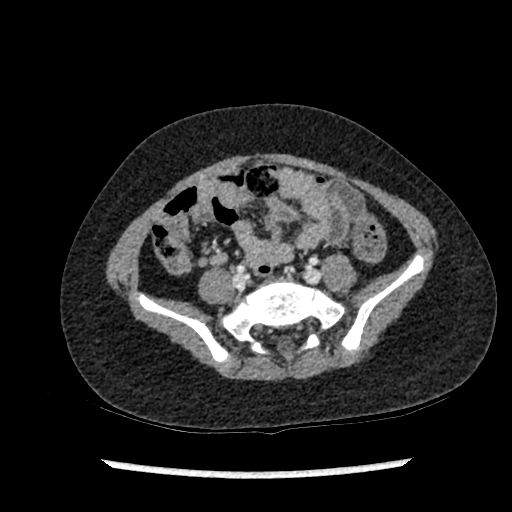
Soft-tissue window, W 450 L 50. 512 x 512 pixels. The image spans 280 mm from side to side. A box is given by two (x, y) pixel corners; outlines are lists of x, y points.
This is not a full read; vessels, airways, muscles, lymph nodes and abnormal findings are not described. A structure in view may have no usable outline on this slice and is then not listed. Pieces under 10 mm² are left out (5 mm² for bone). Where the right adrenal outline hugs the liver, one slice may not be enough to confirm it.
CT, axial slice, 4-year-old boy, IV contrast given.
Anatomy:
| Structure | Location |
|---|---|
| Small intestine | outline (260, 161) (344, 179) (360, 190) (365, 197) (365, 209) (349, 226) (348, 247) (296, 249) (292, 261) (277, 265) (271, 274) (259, 277) (247, 266) (244, 251) (229, 227) (212, 221) (194, 225) (190, 217) (189, 245) (164, 222) (153, 218) (184, 187) (228, 168) |
| Large intestine | (150, 221)-(192, 276); (350, 212)-(387, 263) |
| Bones | outline (141, 294) (159, 306) (177, 314) (200, 321) (209, 330) (214, 340) (227, 352) (228, 356) (223, 361) (217, 361) (214, 359) (206, 343) (193, 328) (186, 323) (170, 316) (145, 309) (138, 299); outline (276, 282) (291, 282) (297, 286) (318, 291) (339, 304) (343, 308) (343, 313) (326, 328) (322, 327) (322, 322) (314, 315) (294, 323) (277, 326) (254, 323) (248, 333) (264, 352) (255, 351) (252, 348) (254, 343) (238, 339) (224, 326) (223, 319) (242, 302) (245, 303) (247, 296) (263, 286); (305, 334)-(318, 348); outline (417, 255) (423, 258) (423, 268) (394, 288) (372, 308) (363, 326) (359, 345) (357, 348) (349, 350) (343, 346) (342, 341) (351, 329) (362, 304) (383, 291) (394, 282) (407, 269) |
| Skin surface | outline (267, 103) (310, 106) (358, 123) (414, 164) (461, 212) (489, 263) (495, 285) (496, 313) (492, 336) (482, 360) (459, 386) (425, 403) (383, 414) (270, 428) (204, 430) (156, 425) (121, 411) (100, 398) (82, 377) (64, 337) (60, 313) (61, 284) (74, 238) (106, 182) (144, 139) (176, 120) (218, 108) |